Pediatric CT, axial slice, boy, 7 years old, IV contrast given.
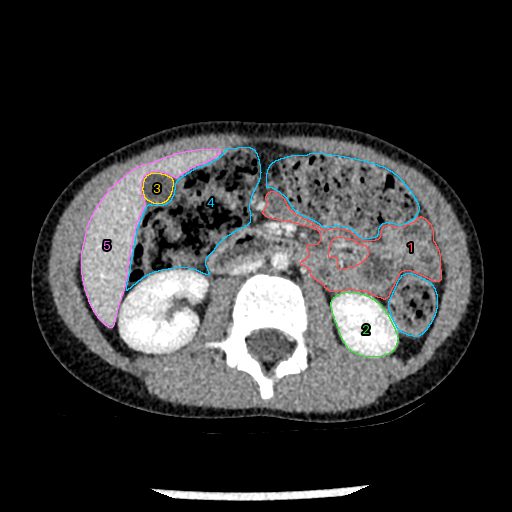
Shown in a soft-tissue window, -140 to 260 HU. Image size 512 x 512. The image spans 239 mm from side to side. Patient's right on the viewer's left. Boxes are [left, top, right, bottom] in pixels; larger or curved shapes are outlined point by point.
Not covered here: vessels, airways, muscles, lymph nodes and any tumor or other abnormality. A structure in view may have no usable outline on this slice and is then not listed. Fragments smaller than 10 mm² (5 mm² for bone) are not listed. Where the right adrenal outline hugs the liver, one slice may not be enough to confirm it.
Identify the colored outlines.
1: small intestine
2: left kidney
3: gallbladder
4: large intestine
5: liver
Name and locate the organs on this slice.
- Liver: outline 197,149 219,149 220,152 176,177 159,171 151,171 143,177 141,193 145,203 133,233 125,286 115,321 112,327 108,327 93,311 82,280 81,251 88,222 107,191 131,170 175,153; 16.0 cm²
- Right kidney: outline 172,270 197,272 208,282 205,295 199,303 191,304 186,296 180,299 174,297 173,304 167,309 173,315 187,306 198,317 197,330 188,343 175,351 155,354 132,349 119,334 118,318 123,300 140,282; 12.0 cm²
- Large intestine: outline 237,147 254,149 260,164 260,178 249,204 250,222 224,238 206,258 208,274 187,267 163,269 146,275 126,290 136,231 146,206 165,204 171,199 180,177 216,159 225,149; outline 309,153 355,158 387,168 413,194 419,206 417,214 403,224 383,223 377,236 371,238 361,238 343,226 323,227 299,214 282,194 266,187 266,173 275,160; [388, 273, 437, 336]; 46.6 cm²
- Gallbladder: [142, 173, 173, 203]; 1.8 cm²
- Duodenum: outline 246,229 257,229 276,237 291,240 302,245 306,253 302,258 292,259 284,251 274,251 261,258 244,262 228,271 217,272 210,269 207,264 210,256 225,240; 5.1 cm²
- Small intestine: outline 270,191 281,195 292,211 322,229 344,228 362,240 377,239 385,225 403,226 420,216 425,218 431,224 433,240 439,250 441,279 433,281 410,270 402,271 385,299 362,290 329,291 310,275 307,267 300,264 308,255 306,245 320,240 319,232 309,226 265,216 262,213 266,206 265,196 with a hole 337,237 364,245 368,250 367,256 354,266 339,268 337,258 328,256 330,243; 16.2 cm²
- Left kidney: outline 344,292 357,292 369,296 385,310 398,337 396,346 391,352 381,356 363,356 347,348 340,336 330,306 333,297; 7.0 cm²
- Bones: outline 258,275 277,276 296,285 303,298 307,322 302,332 307,365 298,373 279,378 275,370 280,362 292,356 298,346 297,340 275,327 253,329 244,337 247,352 259,364 262,374 272,380 273,394 266,399 261,396 259,384 249,373 236,366 229,366 226,352 219,346 208,345 220,343 229,337 237,295 249,279
- Skin surface: outline 209,120 305,121 352,128 415,156 448,183 467,211 477,235 483,266 483,295 479,319 466,350 437,386 404,407 355,421 312,423 271,417 196,419 150,413 123,405 81,382 58,361 38,326 31,288 36,242 54,202 78,174 111,152 166,128